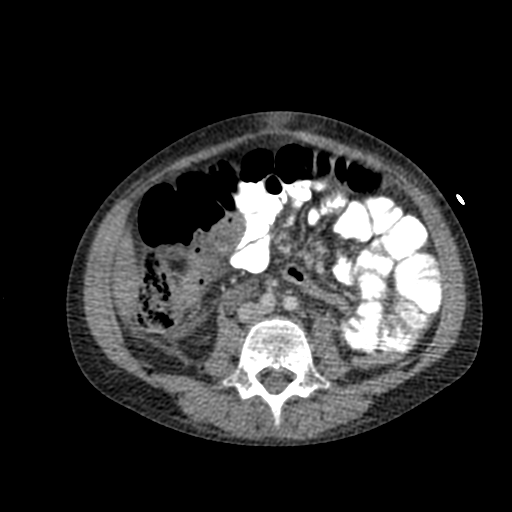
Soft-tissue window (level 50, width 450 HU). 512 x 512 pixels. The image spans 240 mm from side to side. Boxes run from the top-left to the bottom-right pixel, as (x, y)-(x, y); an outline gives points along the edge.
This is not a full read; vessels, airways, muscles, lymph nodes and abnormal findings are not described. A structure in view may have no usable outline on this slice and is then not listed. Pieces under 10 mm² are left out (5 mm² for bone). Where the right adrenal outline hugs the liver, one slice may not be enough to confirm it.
Axial CT image, boy, 5 years old, with intravenous and oral contrast.
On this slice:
[{"structure": "liver", "location": ["outline (128, 223) (131, 229) (139, 277) (137, 306) (131, 323) (127, 323) (120, 315) (112, 290) (112, 271) (116, 250) (122, 232)"]},
{"structure": "small intestine", "location": ["outline (270, 177) (288, 186) (330, 178) (358, 196) (386, 196) (422, 221) (431, 236) (427, 249) (434, 254) (441, 270) (442, 296) (429, 331) (412, 349) (406, 353) (394, 349) (357, 353) (347, 346) (340, 324) (357, 310) (362, 290) (358, 285) (347, 286) (338, 281) (331, 273) (331, 266) (338, 249) (354, 256) (357, 247) (337, 237) (327, 218) (311, 228) (305, 222) (303, 212) (292, 227) (280, 228) (275, 233) (266, 271) (252, 274) (228, 266) (211, 283) (199, 309) (186, 321) (178, 322) (174, 306) (174, 276) (178, 263) (193, 251) (209, 230) (239, 211) (236, 195) (241, 187) (262, 184)"]},
{"structure": "large intestine", "location": ["outline (272, 139) (322, 142) (372, 160) (385, 170) (383, 186) (373, 195) (362, 195) (331, 176) (288, 183) (274, 173) (255, 183) (239, 184) (233, 194) (236, 209) (202, 232) (190, 250) (172, 264) (174, 327) (155, 331) (141, 326) (138, 321) (141, 275) (136, 245) (136, 209) (141, 195) (161, 178) (208, 156)", "outline (294, 262) (298, 264) (322, 289) (331, 292) (342, 293) (349, 302) (350, 310) (341, 311) (336, 309) (291, 284) (283, 276) (282, 272) (287, 264)", "outline (380, 351) (395, 352) (400, 354) (401, 357) (398, 360) (389, 363) (379, 369) (370, 371) (364, 371) (359, 369) (352, 363) (352, 359) (356, 355) (364, 355)"]},
{"structure": "bones", "location": ["outline (273, 319) (287, 320) (303, 332) (310, 349) (311, 363) (324, 380) (324, 387) (311, 391) (305, 397) (296, 394) (288, 397) (281, 405) (277, 423) (270, 405) (260, 395) (243, 398) (234, 387) (226, 388) (223, 385) (231, 371) (239, 365) (244, 342) (252, 327) with a hole (269, 365) (275, 368) (281, 365) (297, 375) (277, 395) (269, 394) (255, 377) (262, 368)"]},
{"structure": "skin surface", "location": ["outline (264, 111) (296, 111) (333, 118) (369, 133) (411, 160) (451, 206) (471, 249) (479, 279) (481, 335) (475, 356) (464, 373) (402, 415) (368, 431) (334, 441) (295, 446) (239, 445) (204, 439) (166, 427) (120, 405) (96, 389) (80, 369) (69, 340) (66, 291) (72, 260) (87, 225) (109, 194) (145, 161) (180, 138) (220, 120)"]}]